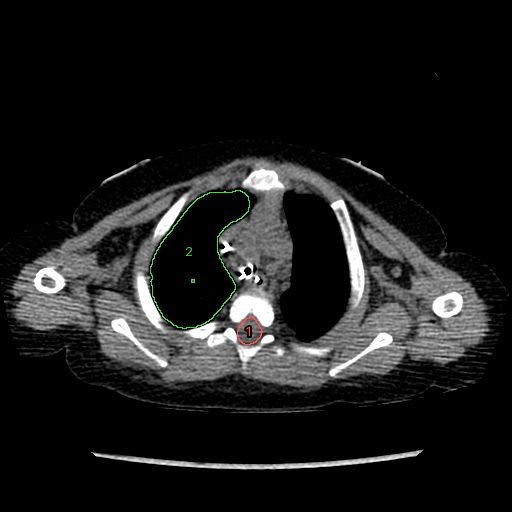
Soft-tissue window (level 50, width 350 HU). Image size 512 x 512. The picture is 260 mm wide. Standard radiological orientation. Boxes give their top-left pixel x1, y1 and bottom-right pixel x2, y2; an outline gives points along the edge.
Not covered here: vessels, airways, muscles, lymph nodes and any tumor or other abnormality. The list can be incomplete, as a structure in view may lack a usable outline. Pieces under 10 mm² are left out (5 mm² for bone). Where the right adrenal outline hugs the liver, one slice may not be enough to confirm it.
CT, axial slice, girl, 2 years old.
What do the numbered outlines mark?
1: spinal canal
2: right lung
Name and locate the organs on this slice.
| Organ or tissue | Where |
|---|---|
| Right lung | outline [235, 190, 248, 196, 248, 211, 226, 226, 217, 237, 219, 257, 235, 289, 205, 323, 196, 327, 177, 327, 162, 316, 152, 296, 150, 266, 154, 254, 197, 198, 209, 192] |
| Spinal canal | x1=237 y1=317 x2=262 y2=344 |
| Esophagus | x1=248 y1=273 x2=268 y2=287 |
| Left lung | outline [289, 191, 314, 194, 327, 203, 339, 226, 348, 267, 350, 286, 342, 315, 330, 329, 309, 341, 295, 336, 280, 309, 280, 297, 290, 284, 293, 254, 284, 211, 284, 196] |
| Skeleton | x1=34 y1=267 x2=64 y2=293; outline [120, 318, 125, 321, 132, 335, 143, 348, 154, 356, 156, 356, 159, 360, 162, 360, 166, 363, 164, 366, 161, 365, 154, 357, 148, 355, 128, 336, 116, 331, 112, 327, 112, 321]; outline [139, 276, 141, 276, 145, 281, 151, 300, 159, 315, 157, 321, 160, 326, 159, 327, 157, 327, 148, 318, 143, 310, 137, 287, 137, 281]; outline [182, 198, 184, 199, 183, 204, 171, 224, 162, 233, 158, 233, 155, 235, 155, 230, 162, 218]; outline [210, 323, 214, 325, 214, 328, 209, 334, 210, 335, 222, 335, 228, 328, 231, 328, 236, 335, 235, 341, 224, 335, 224, 339, 222, 342, 210, 346, 207, 342, 209, 338, 208, 335, 202, 338, 194, 337, 189, 333, 191, 330, 200, 328]; x1=230 y1=296 x2=273 y2=326; outline [269, 335, 273, 338, 272, 340, 264, 342, 261, 348, 257, 349, 244, 364, 240, 357, 237, 347, 239, 345, 249, 349, 253, 346, 257, 346, 265, 336]; x1=244 y1=169 x2=282 y2=189; x1=277 y1=348 x2=283 y2=355; x1=298 y1=348 x2=329 y2=355; outline [380, 333, 388, 334, 391, 336, 392, 340, 387, 345, 374, 348, 361, 355, 354, 361, 339, 369, 333, 375, 330, 374, 331, 370, 353, 359, 365, 350]; outline [338, 200, 341, 200, 343, 202, 347, 212, 347, 216, 353, 230, 353, 235, 361, 259, 364, 279, 363, 289, 359, 298, 358, 291, 354, 288, 352, 284, 352, 270, 350, 260, 348, 257, 348, 250, 346, 247, 344, 234, 340, 222, 338, 220, 339, 219, 336, 215, 334, 208, 332, 207, 332, 204]; x1=433 y1=292 x2=462 y2=317 |
| Outer skin contour | outline [238, 139, 296, 144, 367, 166, 428, 210, 455, 249, 485, 263, 505, 287, 507, 304, 495, 344, 480, 375, 463, 387, 429, 391, 408, 400, 377, 405, 338, 404, 312, 411, 274, 413, 193, 411, 160, 407, 96, 387, 79, 379, 61, 359, 32, 356, 19, 347, 1, 300, 2, 243, 32, 226, 68, 216, 100, 183, 142, 160, 195, 144] |